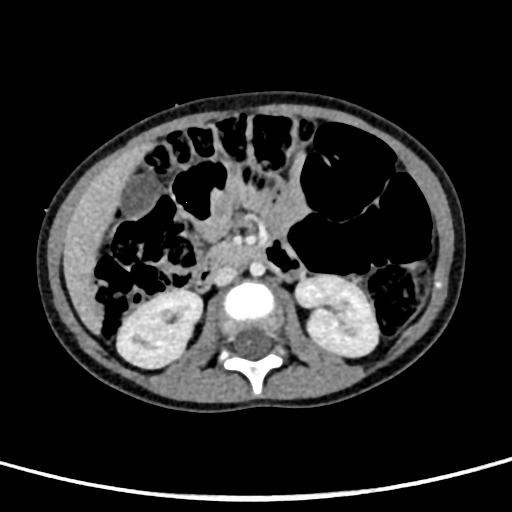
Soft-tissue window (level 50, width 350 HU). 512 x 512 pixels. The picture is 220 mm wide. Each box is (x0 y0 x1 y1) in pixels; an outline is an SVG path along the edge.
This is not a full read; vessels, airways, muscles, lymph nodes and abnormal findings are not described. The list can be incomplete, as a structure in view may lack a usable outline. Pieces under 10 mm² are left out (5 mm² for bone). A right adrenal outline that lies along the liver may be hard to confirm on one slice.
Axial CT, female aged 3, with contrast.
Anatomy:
| Organ or tissue | Where |
|---|---|
| Liver | outline M147 142L149 144L138 162L119 184L115 208L93 259L91 297L99 317L98 331L94 333L79 315L66 281L63 265L66 231L90 183L118 157Z; about 9.9 cm² on this slice |
| Large intestine | outline M162 194L174 200L195 238L198 251L196 273L189 285L166 290L144 300L124 319L114 337L105 340L100 336V313L92 294L93 271L100 244L118 208L125 217L138 218L149 211Z; outline M237 113L305 116L314 121L315 131L326 122H346L380 137L395 150L397 166L415 180L427 201L434 235L433 247L426 261L431 270L428 293L418 312L395 335L387 338L382 335L363 276L312 273L288 242V227L308 209L299 177L303 161L313 148L311 140L296 149L285 168L278 172H267L246 163H233L218 156L198 158L186 165L175 166L165 175L145 169L142 163L144 154L168 133Z; about 67.4 cm² on this slice |
| Right kidney | outline M175 290L192 292L202 301L201 313L182 353L156 368L141 367L126 360L116 345L118 332L125 320L145 302Z; about 8.7 cm² on this slice |
| Gallbladder | (119 175 159 217); about 2.5 cm² on this slice |
| Small intestine | outline M300 149L305 154L297 181L305 210L289 223L283 236L275 235L269 239L263 219L254 211L238 208L236 210L244 214L248 225L233 227L209 243L195 232L169 191L170 183L180 169L202 159L252 166L267 174H278L287 181L292 158Z; about 14.7 cm² on this slice |
| Duodenum | outline M208 253L219 254L229 263L227 265L220 266L216 270L212 278L211 286L206 292L198 293L195 289V282L204 258Z; (261 237 303 279); about 3.5 cm² on this slice |
| Pancreas | (210 241 259 265); about 1.4 cm² on this slice |
| Spinal canal | (234 330 271 358) |
| Left kidney | outline M322 276L345 279L359 288L364 295L378 330L377 343L369 353L354 357L342 356L325 349L309 334L307 322L316 308L302 306L296 298V289L301 281Z; about 9.0 cm² on this slice |
| Skeleton | outline M271 354L279 357L282 360V362L277 367H272L266 372L262 379L261 390L259 393H255L252 382L243 372L236 369H228L224 366L226 360L234 357L248 360L251 362H256Z; (225 283 273 319) |
| Outer skin contour | outline M264 90L313 92L350 102L398 126L435 157L457 193L465 227V268L455 310L432 346L409 367L364 393L329 405L190 413L131 397L89 373L63 347L48 322L37 277V246L47 208L69 174L99 146L129 126L192 100Z |